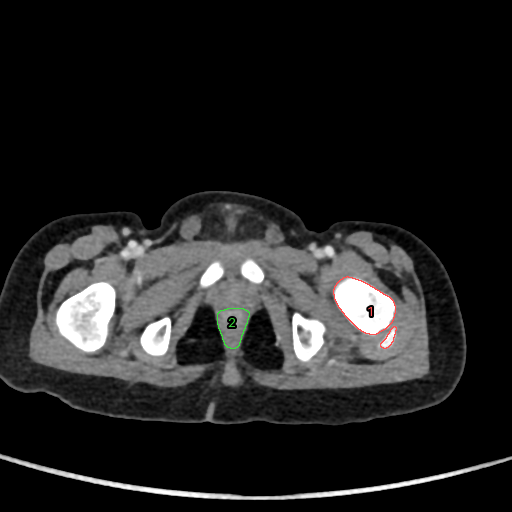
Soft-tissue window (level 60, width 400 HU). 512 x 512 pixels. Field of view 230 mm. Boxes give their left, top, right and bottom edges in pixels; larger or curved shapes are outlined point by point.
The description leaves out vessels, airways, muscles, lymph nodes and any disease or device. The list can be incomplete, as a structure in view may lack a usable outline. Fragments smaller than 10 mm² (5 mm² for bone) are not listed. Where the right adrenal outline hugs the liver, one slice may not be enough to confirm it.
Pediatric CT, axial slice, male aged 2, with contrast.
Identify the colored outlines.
1: left proximal femur
2: rectum
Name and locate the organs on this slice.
Right proximal femur at outline (101, 281) (110, 285) (115, 292) (113, 313) (107, 325) (103, 345) (94, 351) (84, 351) (58, 330) (57, 312) (61, 304) (68, 298). Rectum: left=217, top=308, right=249, bottom=348. The left proximal femur is at left=333, top=276, right=395, bottom=334; left=380, top=326, right=396, bottom=348. The other bones are at left=141, top=319, right=169, bottom=355; left=201, top=263, right=222, bottom=285; left=242, top=261, right=263, bottom=282; left=292, top=315, right=323, bottom=360. Skin surface at outline (207, 191) (240, 192) (265, 198) (315, 227) (345, 221) (379, 222) (402, 228) (420, 239) (445, 268) (463, 320) (465, 362) (452, 391) (430, 407) (362, 423) (327, 426) (220, 425) (107, 417) (1, 383) (1, 278) (24, 244) (38, 230) (65, 216) (94, 212) (126, 212) (144, 220) (154, 220) (182, 198).